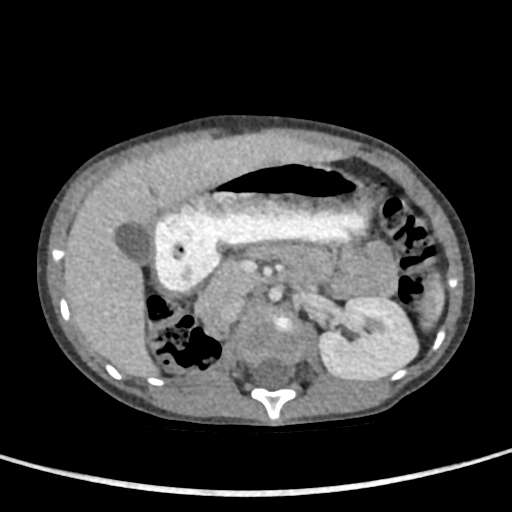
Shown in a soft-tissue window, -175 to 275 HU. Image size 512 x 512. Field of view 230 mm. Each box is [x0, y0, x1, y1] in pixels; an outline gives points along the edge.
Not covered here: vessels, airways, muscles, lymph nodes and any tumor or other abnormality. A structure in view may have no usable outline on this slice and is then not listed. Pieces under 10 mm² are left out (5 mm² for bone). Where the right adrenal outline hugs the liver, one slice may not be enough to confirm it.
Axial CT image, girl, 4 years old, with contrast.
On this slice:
- Liver: outline 262,132 311,140 337,148 347,155 329,161 280,160 248,167 163,204 149,221 125,219 117,222 111,229 111,240 119,252 141,270 145,348 159,372 135,374 113,364 92,346 80,330 66,290 66,245 83,201 107,174 143,156 196,140; area 39.7 cm²
- Gallbladder: outline 126,221 141,222 148,225 151,229 153,237 153,250 149,260 145,263 137,263 131,260 122,252 114,241 114,228 118,224; area 2.7 cm²
- Large bowel: outline 151,292 186,305 204,331 223,344 221,357 213,368 207,372 192,369 183,374 169,374 159,366 148,343 145,297; outline 362,175 394,187 412,211 428,221 437,239 439,263 430,270 423,284 418,302 418,319 396,299 399,279 396,251 378,220 370,194 360,178; area 18.5 cm²
- Stomach: outline 288,162 320,164 356,179 370,205 366,232 358,239 339,246 291,240 238,245 225,250 210,276 185,297 176,298 164,293 152,268 156,247 155,221 160,211 174,201 246,170; area 34.5 cm²
- Duodenum: outline 204,289 207,289 214,294 227,297 220,310 220,315 222,320 228,325 229,330 226,338 222,340 211,334 206,329 202,319 197,315 195,311 196,296 200,291; area 2.3 cm²
- Pancreas: outline 232,253 235,253 241,257 241,260 236,265 237,270 241,274 256,274 259,276 259,281 256,287 241,296 214,291 209,288 209,285 216,271 224,260; outline 272,244 299,250 321,272 374,278 382,284 383,289 376,293 359,293 348,297 333,296 312,281 292,275 282,261 271,258 251,257 247,253 252,246; area 7.8 cm²
- Vertebral canal: outline 267,357 281,359 289,365 291,368 291,377 286,385 277,389 270,390 256,383 253,377 253,370 261,360
- Small bowel: outline 369,239 383,240 393,249 396,263 396,282 393,294 390,296 383,295 385,285 378,277 355,272 324,271 303,250 287,243 337,249 352,246; area 5.7 cm²
- Left kidney: outline 362,296 384,297 398,304 415,331 419,351 411,361 379,379 337,377 326,369 318,340 328,330 350,339 356,338 359,332 349,322 344,304 351,298; area 12.2 cm²
- Spleen: outline 435,270 439,274 443,285 443,306 435,324 430,329 426,330 422,326 420,320 421,303 426,283 432,272; area 2.1 cm²
- Bone: [52, 251, 61, 261]; [60, 300, 69, 319]; [106, 365, 121, 379]; [148, 378, 161, 384]; outline 257,388 262,388 269,392 274,392 281,389 291,389 295,392 295,395 291,399 282,404 278,416 273,419 269,416 266,407 259,400 252,397 252,391; [276, 317, 289, 329]; [394, 369, 406, 378]; [434, 329, 445, 348]; [450, 279, 456, 286]
- Body surface (skin): outline 218,114 296,117 370,135 410,159 456,212 473,261 473,306 467,329 445,365 426,383 389,408 353,419 277,427 206,425 163,419 136,410 102,390 70,361 55,340 42,310 36,264 42,224 58,191 83,163 114,144 157,128